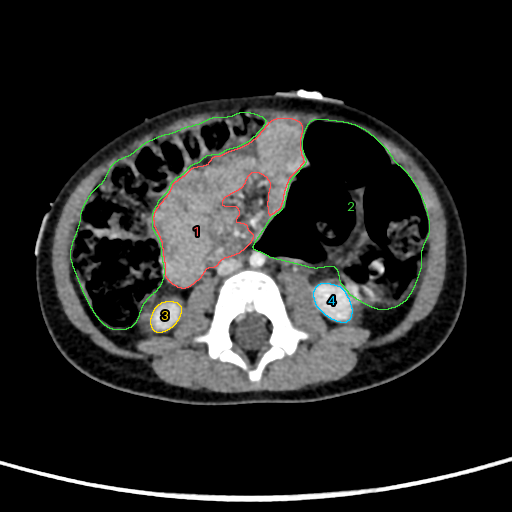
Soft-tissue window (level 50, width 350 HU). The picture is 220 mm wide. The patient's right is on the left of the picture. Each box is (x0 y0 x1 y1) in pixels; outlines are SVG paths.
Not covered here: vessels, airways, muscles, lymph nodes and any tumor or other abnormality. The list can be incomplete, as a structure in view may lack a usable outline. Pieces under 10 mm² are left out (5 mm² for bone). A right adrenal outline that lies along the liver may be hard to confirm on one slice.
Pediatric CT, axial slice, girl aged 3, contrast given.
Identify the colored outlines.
1: small intestine
2: large intestine
3: right kidney
4: left kidney
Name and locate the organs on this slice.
| Structure | Location |
|---|---|
| Small intestine | outline M276 118H292L301 123L300 149L304 161L289 178L280 208L269 215L270 183L262 174L252 172L241 188L222 201L225 206L238 208L236 221L247 225L253 234L251 242L239 253L207 268L190 286L181 288L172 284L165 276L162 242L154 226L156 208L172 184L191 168L205 165L212 157L247 144Z |
| Large intestine | outline M239 112L262 116L265 124L249 141L219 154L207 155L171 183L152 214V227L161 246L162 282L143 304L131 327H107L90 307L70 259L80 213L88 196L102 182L115 161L145 142L212 117H226Z; outline M313 119L348 122L368 131L408 173L421 194L429 219V233L421 251V268L409 296L395 307L377 309L356 299L340 283L333 266L308 267L269 257L252 247L268 220L282 208L290 180L306 161L302 137L307 124Z |
| Right kidney | (150 301 181 332) |
| Left kidney | (313 283 352 322) |
| Bones | outline M245 271L262 273L273 281L290 325L306 335L297 341L291 354L285 352L282 357L269 361L263 367L258 380H252L250 372L258 368L264 355L273 347L270 339L274 326L265 314L256 310L247 311L239 313L229 323L228 334L232 343L230 350L243 361L245 368L223 361L219 357L213 358L209 353L208 343L199 340L210 332L225 282Z |
| Skin surface | outline M266 93L296 94L348 104L405 136L435 166L455 201L467 255L465 294L453 329L432 356L408 373L370 389L307 403L190 405L135 395L85 375L57 347L46 326L39 301L36 243L42 221L53 200L67 180L98 149L135 124L198 100Z |